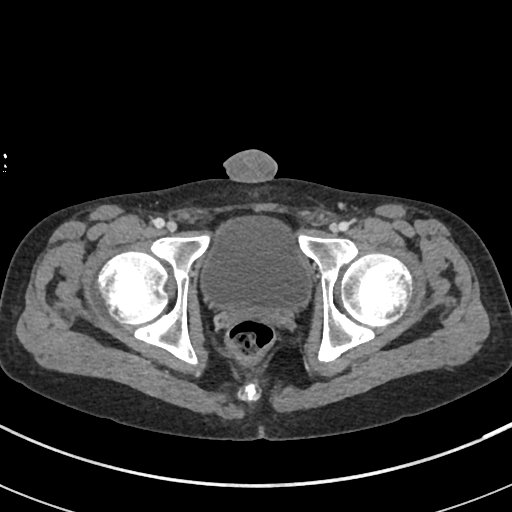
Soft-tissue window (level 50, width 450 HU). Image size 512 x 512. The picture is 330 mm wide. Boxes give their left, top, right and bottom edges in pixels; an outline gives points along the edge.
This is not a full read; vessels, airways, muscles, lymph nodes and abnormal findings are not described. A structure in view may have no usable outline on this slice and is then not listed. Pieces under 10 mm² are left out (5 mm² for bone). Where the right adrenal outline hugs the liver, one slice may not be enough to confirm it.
Pediatric CT, axial slice, 5-year-old boy, with contrast.
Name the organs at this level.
Urinary bladder, rectum, right femoral head and left femoral head.
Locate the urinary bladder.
Outline (249, 215) (273, 218) (291, 230) (311, 277) (309, 297) (301, 306) (281, 310) (225, 309) (213, 305) (204, 296) (200, 275) (219, 227) (228, 220); 35.5 cm².
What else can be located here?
- Rectum: left=226, top=319, right=275, bottom=368; 7.5 cm²
- Right femoral head: outline (127, 252) (140, 252) (150, 256) (162, 266) (167, 275) (163, 285) (168, 296) (165, 304) (154, 317) (140, 323) (125, 323) (117, 319) (106, 307) (98, 287) (98, 276) (104, 265) (112, 258); 16.5 cm²
- Left femoral head: outline (374, 254) (390, 256) (403, 264) (409, 271) (412, 283) (412, 295) (404, 312) (394, 322) (385, 325) (371, 325) (356, 319) (347, 310) (342, 298) (342, 280) (348, 269) (358, 259); 16.9 cm²
- Other bones: outline (204, 235) (209, 238) (207, 247) (190, 264) (187, 271) (186, 324) (189, 342) (197, 361) (194, 364) (180, 359) (162, 347) (138, 339) (134, 333) (137, 329) (152, 324) (167, 315) (175, 307) (178, 297) (174, 268) (166, 259) (157, 256) (151, 250) (153, 243) (161, 238); left=246, top=384, right=255, bottom=399; outline (301, 235) (349, 240) (357, 249) (356, 255) (347, 263) (343, 263) (337, 271) (332, 289) (332, 302) (341, 314) (355, 324) (370, 329) (374, 336) (347, 349) (330, 361) (321, 361) (318, 358) (324, 319) (322, 276) (318, 264) (302, 251) (299, 243)
- Skin surface: outline (245, 150) (265, 153) (280, 173) (288, 178) (352, 192) (418, 200) (439, 206) (464, 221) (487, 248) (510, 295) (510, 371) (476, 391) (419, 415) (351, 435) (292, 443) (196, 441) (146, 433) (48, 399) (1, 371) (1, 281) (17, 247) (39, 222) (58, 210) (82, 202) (214, 178) (223, 171) (231, 157)